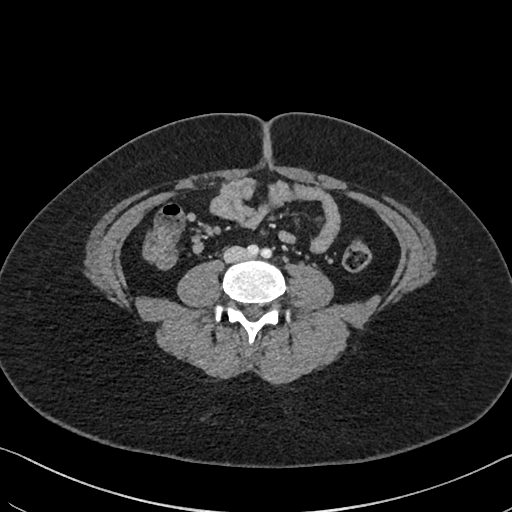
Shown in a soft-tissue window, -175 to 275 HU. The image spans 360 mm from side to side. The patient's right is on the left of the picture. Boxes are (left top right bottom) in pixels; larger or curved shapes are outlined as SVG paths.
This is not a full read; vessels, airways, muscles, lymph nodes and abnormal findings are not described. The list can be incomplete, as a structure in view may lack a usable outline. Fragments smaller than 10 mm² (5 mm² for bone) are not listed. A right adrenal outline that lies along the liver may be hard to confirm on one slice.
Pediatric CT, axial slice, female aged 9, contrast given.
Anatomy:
[{"structure": "large intestine", "location": ["(142 202 185 270)", "(342 239 372 273)"], "area": "about 14.2 cm² on this slice"},
{"structure": "small intestine", "location": ["outline M249 177L255 180V189L249 199L242 201L249 208H256L266 201V186L276 180L309 184L323 189L335 202L341 217L339 231L328 248L322 253H314L309 247L310 242L320 234L326 221L324 207L317 199H299L280 205L270 211L255 229L244 227L234 219L217 217L210 212V201L218 195L220 184Z", "(277 229 296 244)"], "area": "about 20.9 cm² on this slice"},
{"structure": "skeleton", "location": ["(216 306 222 320)", "(223 261 286 303)", "outline M228 308L239 311L250 322H256L264 314L273 310L277 312L278 319L277 322L274 324L265 323L257 331L253 341L250 343L248 339V333L242 324L237 320L233 322L229 320Z"]},
{"structure": "outer skin contour", "location": ["outline M216 112H238L261 118L307 112L350 122L411 155L444 182L476 215L497 245L511 274L510 385L476 422L429 445L368 463L233 467L102 445L45 419L16 392L0 369V268L18 237L57 194L126 142L171 122Z"]}]